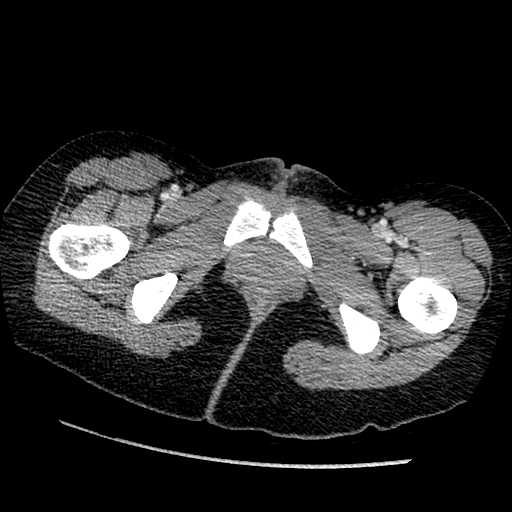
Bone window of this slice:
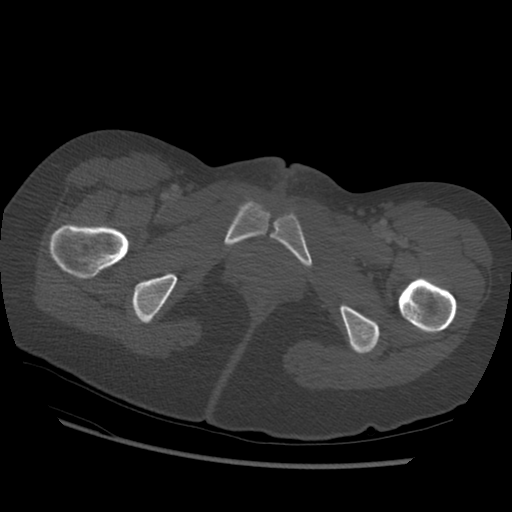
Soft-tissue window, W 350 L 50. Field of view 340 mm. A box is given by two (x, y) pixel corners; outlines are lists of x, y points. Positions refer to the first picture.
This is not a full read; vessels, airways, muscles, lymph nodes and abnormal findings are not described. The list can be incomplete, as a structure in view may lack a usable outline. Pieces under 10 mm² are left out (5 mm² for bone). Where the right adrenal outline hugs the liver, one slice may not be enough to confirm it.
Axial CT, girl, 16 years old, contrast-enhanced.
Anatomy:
[{"structure": "right proximal femur", "location": ["outline (67, 224) (78, 227) (113, 228) (127, 238) (129, 243) (127, 251) (121, 259) (90, 277) (80, 277) (65, 271) (50, 253) (50, 237) (57, 228)"]},
{"structure": "uterus and cervix", "location": ["(234, 239)-(300, 291)"]},
{"structure": "rectum", "location": ["(244, 280)-(281, 316)"]},
{"structure": "left proximal femur", "location": ["(398, 278)-(456, 330)"]},
{"structure": "other bones", "location": ["(132, 273)-(177, 323)", "(224, 201)-(269, 245)", "outline (289, 213) (292, 213) (295, 216) (301, 227) (307, 249) (311, 257) (311, 264) (309, 266) (304, 265) (283, 244) (270, 236) (274, 230) (274, 222) (278, 218)", "(340, 304)-(379, 353)", "(429, 278)-(436, 284)"]},
{"structure": "skin surface", "location": ["outline (102, 130) (122, 130) (149, 136) (210, 166) (276, 158) (317, 170) (342, 188) (358, 194) (402, 184) (438, 182) (467, 189) (482, 197) (510, 226) (510, 296) (491, 354) (469, 395) (444, 413) (388, 431) (370, 429) (333, 439) (282, 439) (256, 432) (230, 431) (143, 409) (109, 395) (23, 349) (14, 337) (1, 296) (1, 215) (24, 182) (52, 153) (75, 138)"]}]